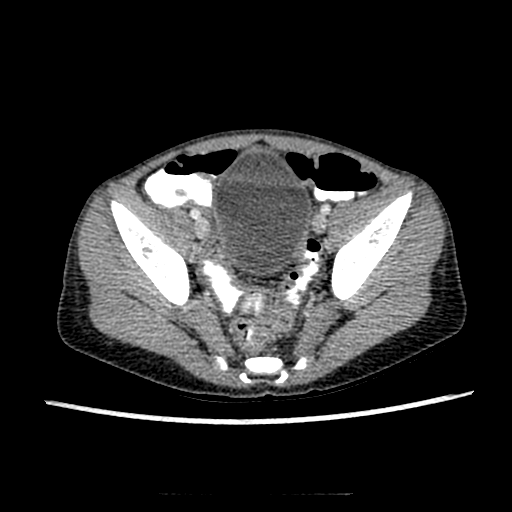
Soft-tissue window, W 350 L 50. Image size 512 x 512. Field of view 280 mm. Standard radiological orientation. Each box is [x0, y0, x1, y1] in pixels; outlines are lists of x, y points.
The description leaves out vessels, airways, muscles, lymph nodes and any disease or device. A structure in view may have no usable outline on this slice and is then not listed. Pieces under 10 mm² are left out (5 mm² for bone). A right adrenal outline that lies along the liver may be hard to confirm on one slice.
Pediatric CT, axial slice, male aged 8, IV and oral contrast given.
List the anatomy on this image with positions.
Large intestine: outline 222,149 233,149 237,154 214,178 211,201 208,205 159,204 146,198 140,190 144,176 154,168 179,157 196,156; outline 311,233 316,233 324,239 325,251 317,278 300,307 287,309 255,305 233,313 221,312 201,271 206,260 217,257 247,280 272,279 294,263; outline 294,150 333,151 346,154 364,165 377,182 371,190 358,198 336,201 318,200 308,191 303,180 284,156 286,152
Urinary bladder: outline 254,149 276,154 301,181 309,201 307,226 298,248 283,264 263,272 242,269 228,256 220,239 215,211 218,179 243,152
Rectum: outline 256,309 266,310 276,318 278,334 275,343 267,352 250,355 242,351 236,345 230,332 229,322 233,316
Bones: outline 113,201 128,209 155,236 182,257 189,285 188,295 183,303 176,304 169,301 132,257 113,216 111,209; [217, 357, 226, 369]; [237, 372, 251, 382]; outline 256,357 277,358 281,361 282,364 278,369 270,373 254,372 246,366 245,362 250,358; [276, 371, 287, 382]; [296, 359, 305, 369]; outline 407,193 411,195 409,206 393,242 356,293 346,299 339,298 332,287 332,272 336,254 395,199
Skin surface: outline 244,128 279,128 317,136 348,152 400,168 424,180 441,200 454,235 466,304 465,318 459,330 433,347 359,381 291,398 250,401 172,389 107,365 67,345 58,330 58,302 70,235 89,195 106,179 151,156 200,136